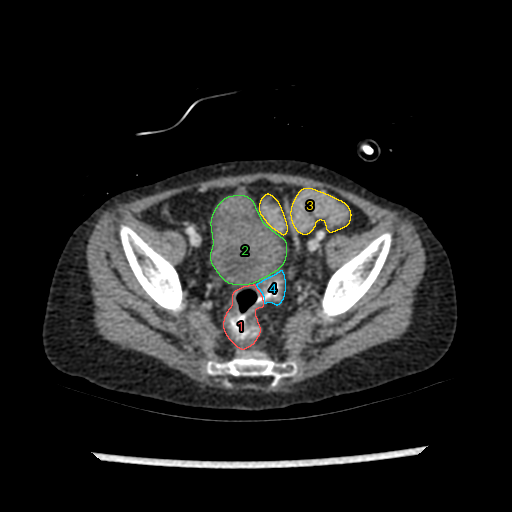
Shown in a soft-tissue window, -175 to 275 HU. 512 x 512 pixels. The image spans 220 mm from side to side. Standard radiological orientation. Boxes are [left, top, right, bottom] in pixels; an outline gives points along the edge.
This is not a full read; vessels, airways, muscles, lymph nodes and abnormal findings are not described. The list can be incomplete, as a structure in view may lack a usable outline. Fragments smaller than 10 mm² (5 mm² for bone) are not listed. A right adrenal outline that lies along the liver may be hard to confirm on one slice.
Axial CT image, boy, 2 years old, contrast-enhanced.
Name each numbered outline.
1: rectum
2: bladder
3: small bowel
4: large bowel
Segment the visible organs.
| Structure | Location |
|---|---|
| Bladder | outline 233,195 250,198 262,221 286,242 283,264 269,275 249,284 228,283 219,275 210,260 213,244 210,225 212,214 224,198 |
| Rectum | outline 253,284 260,292 263,300 263,306 255,310 260,332 253,344 241,349 226,335 223,328 223,321 226,312 232,304 233,292 243,286 |
| Large bowel | outline 280,270 282,270 285,279 285,291 283,299 277,305 271,302 264,303 264,297 256,284 |
| Small bowel | outline 267,193 272,195 278,201 283,212 287,225 287,231 283,235 272,228 260,214 260,200; outline 303,188 315,189 344,202 348,206 351,214 349,223 340,229 329,232 326,229 324,221 320,219 315,223 315,226 309,233 302,234 298,232 292,223 290,211 296,195 |
| Bone | outline 123,227 133,231 175,270 182,292 178,309 174,310 161,306 142,287 129,264 124,250 120,233; outline 242,358 268,360 271,362 276,360 283,362 287,360 289,363 293,362 297,365 298,375 297,374 294,376 286,377 281,380 278,379 273,385 272,384 276,377 272,373 257,375 253,377 238,374 229,374 223,376 212,373 208,369 208,363 210,361 228,363 235,359; [222, 379, 232, 387]; outline 383,234 389,234 390,244 385,260 374,281 365,293 348,309 335,315 329,316 326,314 322,303 332,276 344,264 |
| Body surface (skin) | outline 264,159 298,160 343,174 409,209 428,226 447,256 456,296 454,333 446,351 433,365 414,375 365,391 262,412 198,409 119,393 69,375 54,365 43,341 48,293 66,243 91,213 117,194 188,170 221,162 |